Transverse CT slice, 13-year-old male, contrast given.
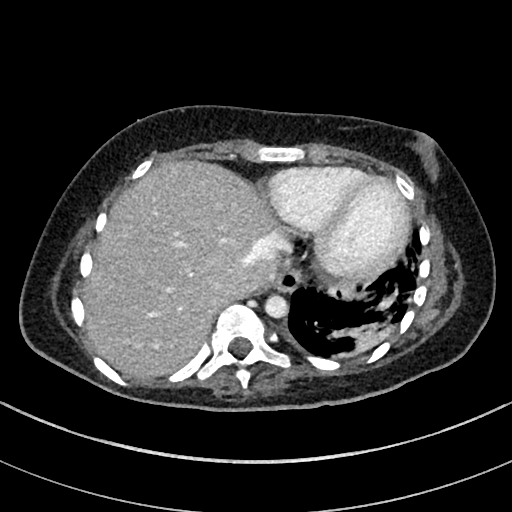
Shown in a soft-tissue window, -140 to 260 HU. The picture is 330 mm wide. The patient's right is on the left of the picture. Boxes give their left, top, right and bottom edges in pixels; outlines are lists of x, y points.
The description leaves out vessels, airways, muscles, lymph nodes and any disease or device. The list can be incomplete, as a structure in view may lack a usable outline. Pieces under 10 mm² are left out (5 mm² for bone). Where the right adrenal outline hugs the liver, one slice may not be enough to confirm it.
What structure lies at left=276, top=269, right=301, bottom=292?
Esophagus.
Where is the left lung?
Outline (308, 287) (313, 287) (328, 297) (342, 302) (369, 303) (379, 312) (380, 318) (369, 323) (334, 329) (331, 332) (331, 336) (336, 339) (350, 338) (352, 341) (350, 349) (328, 356) (314, 354) (297, 341) (288, 327) (291, 297) (299, 288); left=375, top=265, right=415, bottom=295; left=410, top=237, right=419, bottom=253.
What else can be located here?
- Liver: outline (188, 160) (220, 166) (258, 193) (277, 220) (280, 230) (255, 240) (239, 261) (247, 265) (273, 260) (276, 269) (267, 287) (233, 299) (217, 312) (198, 349) (179, 368) (155, 376) (130, 373) (104, 359) (88, 335) (85, 287) (96, 246) (112, 208) (130, 185) (153, 168)
- Spinal canal: left=231, top=337, right=251, bottom=355
- Heart: outline (306, 164) (370, 170) (388, 178) (399, 188) (409, 208) (410, 227) (402, 251) (391, 264) (372, 277) (347, 283) (327, 281) (318, 274) (304, 248) (277, 218) (262, 190) (262, 184) (270, 174) (289, 166)
- Skeleton: left=72, top=298, right=84, bottom=325; left=81, top=254, right=92, bottom=276; outline (95, 358) (99, 358) (111, 368) (118, 375) (124, 384) (120, 384) (110, 379) (98, 369) (94, 362); left=96, top=214, right=106, bottom=231; left=132, top=161, right=150, bottom=178; outline (204, 344) (207, 345) (209, 353) (199, 367) (193, 373) (182, 380) (172, 381) (170, 377) (193, 359); outline (234, 305) (244, 306) (253, 312) (263, 327) (263, 340) (272, 350) (287, 357) (289, 363) (287, 367) (261, 359) (252, 363) (240, 363) (253, 349) (253, 344) (248, 338) (237, 335) (227, 346) (227, 351) (236, 361) (221, 365) (203, 379) (198, 377) (198, 373) (214, 356) (212, 336) (217, 330) (218, 319) (226, 309); left=236, top=370, right=249, bottom=387; left=259, top=148, right=303, bottom=161; left=309, top=357, right=339, bottom=370; left=368, top=342, right=389, bottom=362; left=396, top=177, right=413, bottom=199; left=400, top=311, right=414, bottom=332; left=413, top=286, right=426, bottom=305; left=420, top=227, right=429, bottom=244; left=420, top=260, right=429, bottom=277
- Outer skin contour: outline (192, 105) (356, 116) (417, 130) (432, 138) (465, 182) (493, 249) (493, 306) (470, 347) (446, 367) (377, 397) (346, 405) (265, 413) (198, 411) (132, 401) (101, 390) (39, 355) (22, 334) (18, 309) (30, 260) (58, 199) (92, 155) (118, 132) (151, 114)